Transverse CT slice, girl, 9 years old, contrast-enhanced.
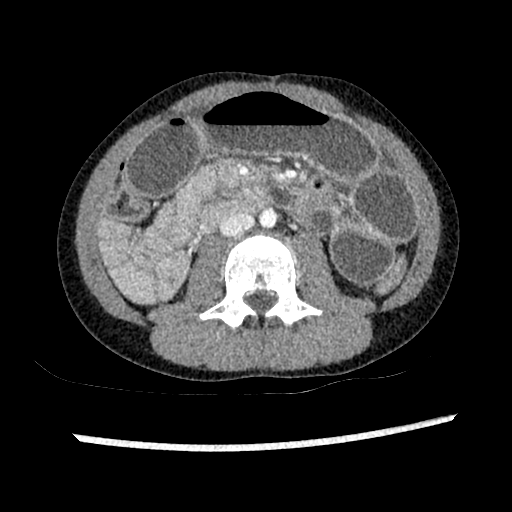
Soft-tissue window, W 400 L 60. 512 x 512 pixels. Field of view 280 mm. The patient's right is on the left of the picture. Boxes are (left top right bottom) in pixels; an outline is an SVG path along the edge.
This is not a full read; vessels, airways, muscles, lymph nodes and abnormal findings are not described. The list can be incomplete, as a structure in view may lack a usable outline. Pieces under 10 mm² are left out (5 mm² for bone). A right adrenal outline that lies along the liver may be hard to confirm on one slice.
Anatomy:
Small bowel: outline M256 88L280 92L335 112L363 128L377 143L380 162L384 166L398 168L411 187L418 213L415 233L395 247L394 263L382 278L371 285L361 286L334 268L329 256L330 241L325 235L300 225L276 207L266 205L251 215L235 213L226 217L213 232L196 228L187 245L191 260L189 271L169 301L160 304L130 301L115 285L105 266L97 239L96 221L104 216L143 229L152 222L164 202L163 196L145 197L130 187L125 169L132 148L168 116L195 114L224 98Z; area 118.5 cm²
Large bowel: outline M122 159L125 160L123 179L127 187L135 195L148 202L150 207L147 215L143 219L134 223L116 219L106 214L103 210V203L108 188L116 168Z; outline M402 253L405 254L407 257L408 267L401 283L391 292L385 295H377L374 292L375 286L392 270L398 256Z; area 6.8 cm²
Bone: outline M256 235L278 240L295 257V293L302 302L321 310L319 315H306L290 324H286L277 315L267 316L266 312L277 303L279 297L272 289L257 287L242 296L244 303L255 314H247L239 325L232 327L220 318H200V314L226 296L223 273L231 250L240 242Z
Body surface (skin): outline M212 72L299 73L347 81L385 106L433 158L455 203L459 230L457 258L441 304L427 324L408 342L373 363L342 375L192 381L152 371L121 357L99 342L80 322L66 296L57 258L60 216L74 178L93 150L139 105L173 84Z